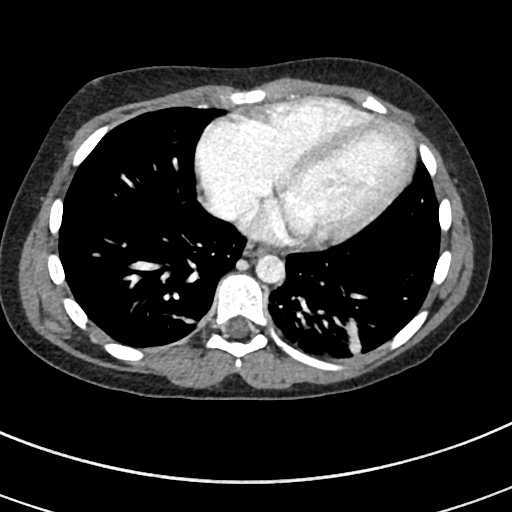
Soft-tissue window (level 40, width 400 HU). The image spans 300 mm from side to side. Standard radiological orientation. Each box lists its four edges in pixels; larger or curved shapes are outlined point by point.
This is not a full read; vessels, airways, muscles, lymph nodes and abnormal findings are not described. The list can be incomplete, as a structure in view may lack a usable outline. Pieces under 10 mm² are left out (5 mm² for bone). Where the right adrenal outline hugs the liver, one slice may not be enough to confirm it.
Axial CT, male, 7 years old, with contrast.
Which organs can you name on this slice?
Spinal canal, right lung, left lung, heart and esophagus.
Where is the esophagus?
At left=243, top=241, right=268, bottom=262; 1.4 cm².
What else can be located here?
- Spinal canal: left=226, top=316, right=249, bottom=339
- Right lung: outline (168, 108) (215, 111) (201, 129) (193, 150) (194, 199) (210, 216) (231, 225) (242, 238) (243, 246) (233, 266) (217, 279) (211, 303) (198, 319) (176, 313) (162, 314) (190, 326) (188, 333) (167, 343) (131, 345) (106, 332) (74, 296) (60, 258) (64, 201) (78, 169) (108, 133) (143, 114) with a hole (173, 155) (180, 164) (177, 172) (171, 166) with a hole (120, 170) (134, 182) (138, 187) (136, 190) (118, 178) with a hole (182, 233) (193, 243) (200, 241) (204, 246) (193, 248) (180, 235) with a hole (104, 237) (118, 243) (123, 240) (128, 246) (122, 249) (105, 242) with a hole (187, 257) (203, 266) (201, 278) (192, 284) (183, 282) (191, 271) (185, 261) with a hole (132, 261) (167, 261) (177, 267) (167, 280) (167, 286) (157, 279) (161, 271) (156, 270) (144, 272) (144, 277) (129, 290) (128, 283) (121, 278) (131, 271) (124, 265) with a hole (170, 289) (180, 294) (179, 300) (165, 302) (161, 298) with a hole (143, 293) (150, 294) (148, 301) (137, 305) (130, 313) (131, 303); 95.3 cm²
- Left lung: outline (421, 166) (429, 175) (437, 204) (439, 246) (427, 292) (411, 318) (388, 339) (367, 350) (362, 344) (356, 318) (329, 313) (322, 307) (312, 310) (303, 295) (293, 294) (289, 298) (299, 305) (298, 309) (291, 311) (293, 325) (300, 332) (278, 324) (269, 307) (274, 304) (281, 310) (284, 305) (270, 297) (288, 281) (288, 257) (291, 254) (327, 252) (369, 230) (412, 184) with a hole (340, 283) (347, 291) (364, 293) (370, 299) (342, 297); left=301, top=332, right=321, bottom=352; left=329, top=336, right=345, bottom=355; 51.1 cm²
- Heart: outline (306, 95) (343, 98) (359, 110) (398, 124) (412, 136) (417, 157) (409, 184) (361, 230) (325, 249) (290, 252) (246, 236) (234, 224) (202, 207) (195, 188) (194, 155) (202, 133) (215, 118) (244, 106); 91.5 cm²
- Bones: left=48, top=255, right=64, bottom=283; left=49, top=200, right=62, bottom=232; outline (66, 299) (74, 301) (85, 314) (86, 321) (84, 327) (79, 326) (66, 311) (64, 305) (64, 300); outline (104, 127) (107, 128) (105, 132) (93, 148) (79, 163) (74, 164) (74, 157) (80, 146) (93, 133); left=105, top=344, right=142, bottom=360; outline (259, 334) (265, 338) (265, 345) (239, 357) (224, 349) (218, 347) (209, 347) (207, 345) (208, 341) (214, 335) (219, 336) (228, 343) (237, 342) (241, 344) (248, 344); left=216, top=275, right=266, bottom=325; left=231, top=90, right=264, bottom=103; left=236, top=360, right=240, bottom=366; outline (272, 331) (283, 343) (291, 348) (310, 358) (327, 364) (338, 366) (338, 368) (323, 369) (296, 359) (276, 342) (272, 335); left=363, top=97, right=385, bottom=112; outline (422, 312) (425, 312) (426, 315) (421, 325) (407, 340) (396, 347) (392, 347) (392, 343) (396, 335); outline (421, 145) (425, 146) (430, 151) (435, 160) (436, 169) (433, 174) (430, 173) (422, 160) (422, 156) (420, 153); left=434, top=252, right=450, bottom=283; left=439, top=200, right=451, bottom=229
- Skin surface: outline (315, 57) (366, 60) (404, 74) (438, 104) (461, 137) (481, 179) (491, 220) (489, 276) (473, 313) (417, 365) (359, 389) (303, 399) (218, 400) (136, 395) (73, 377) (51, 366) (26, 347) (1, 315) (1, 226) (44, 137) (66, 103) (92, 80) (123, 70) (168, 65) (238, 68)